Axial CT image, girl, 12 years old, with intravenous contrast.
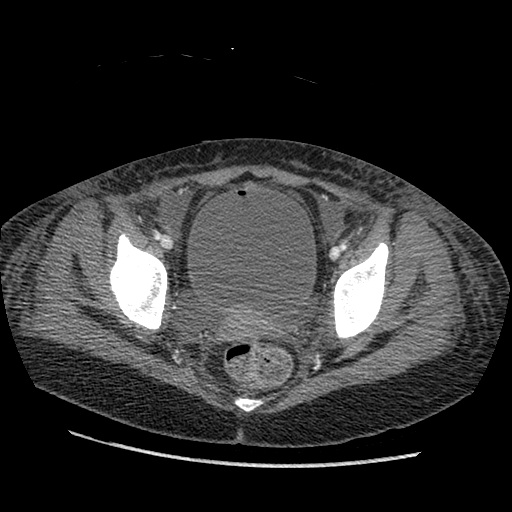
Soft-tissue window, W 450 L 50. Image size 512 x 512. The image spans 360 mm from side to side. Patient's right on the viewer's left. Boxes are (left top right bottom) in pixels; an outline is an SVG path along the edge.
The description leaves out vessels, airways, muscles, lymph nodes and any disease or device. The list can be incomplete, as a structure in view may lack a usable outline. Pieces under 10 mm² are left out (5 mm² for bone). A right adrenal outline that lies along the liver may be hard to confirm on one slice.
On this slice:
Urinary bladder: outline M246 187L268 188L293 198L307 213L313 232L315 276L311 289L292 315L266 326L243 325L219 316L195 295L189 277L188 240L196 214L213 198Z. Rectum: outline M243 340L274 344L286 350L293 363L288 377L278 386L267 390L245 388L230 379L223 368L224 352L230 345Z. The bones are at outline M122 234L134 247L157 258L165 268L167 283L162 317L159 326L154 329L131 320L122 311L111 289L110 274L117 259V245Z; outline M240 398L258 400L260 401V403L249 410H245L236 403V401Z; outline M380 243H384L388 250L384 292L380 308L364 330L352 336L340 337L335 329L333 314L335 285L344 272L367 259Z. Skin surface at outline M228 138L303 142L373 164L435 199L490 246L510 281V294L491 354L466 396L438 414L402 429L326 447L269 449L199 443L148 433L73 405L47 393L34 382L16 344L1 295V226L34 202L112 168L199 142Z.